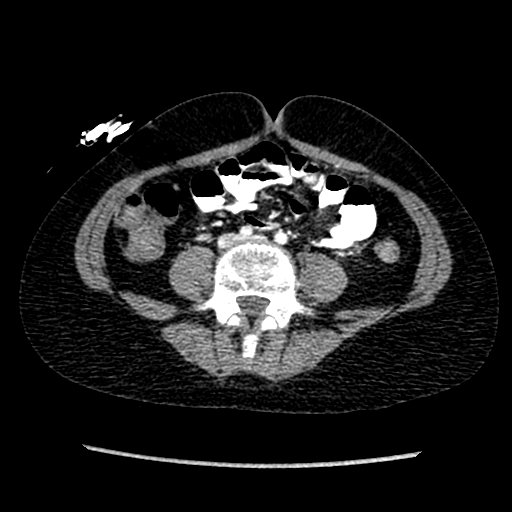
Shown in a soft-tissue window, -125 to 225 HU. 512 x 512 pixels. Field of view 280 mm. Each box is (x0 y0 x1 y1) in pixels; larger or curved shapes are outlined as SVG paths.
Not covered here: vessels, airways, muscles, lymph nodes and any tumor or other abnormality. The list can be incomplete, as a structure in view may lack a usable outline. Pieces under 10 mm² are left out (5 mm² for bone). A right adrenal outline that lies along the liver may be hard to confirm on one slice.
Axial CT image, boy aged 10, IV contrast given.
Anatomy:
- Small bowel: outline M264 139L284 150L304 155L322 171L337 173L351 185L366 187L376 209L372 234L347 247L315 245L340 219L339 206L332 204L319 208L318 193L297 177L293 178L291 185L273 184L261 188L253 197L255 208L236 212L202 211L190 190V175L197 170L215 168L225 158L240 155Z; outline M245 213H249L262 220L274 222L278 225L268 230H260L250 227L242 221L241 216Z; (288 197 308 217)
- Large bowel: outline M155 181H167L176 186L181 197V210L178 217L163 229L162 254L151 261H132L124 254L128 233L114 227V216L125 197L141 193L148 184Z; (374 237 400 263)
- Bone: (103 127 126 140); outline M246 243L260 248H276L287 257L291 265L294 297L303 309L293 312L283 327L277 325L274 328H262V322L269 315L265 310L270 300L259 295L236 297L240 310L234 314L239 318L237 324H229L227 320L224 323L219 321L213 308H199L216 293L215 266L230 250Z; (243 335 256 356)
- Body surface (skin): outline M218 92L245 93L271 109L301 96L343 100L388 125L437 171L477 225L497 281L499 307L495 339L488 356L474 375L452 389L384 409L299 415L195 409L123 399L73 383L39 357L22 325L19 285L28 247L49 210L97 159L149 120L181 102Z; outline M120 112L124 114L121 118L123 122L129 121L135 117L137 118L126 132L115 137L108 144L105 142V137L107 134L104 133L99 138L98 141L91 147L80 145L76 148L74 146L79 141L78 137L82 130L92 128L98 123L104 122Z